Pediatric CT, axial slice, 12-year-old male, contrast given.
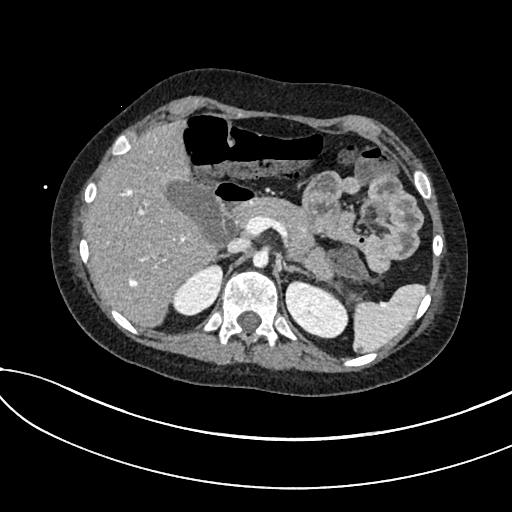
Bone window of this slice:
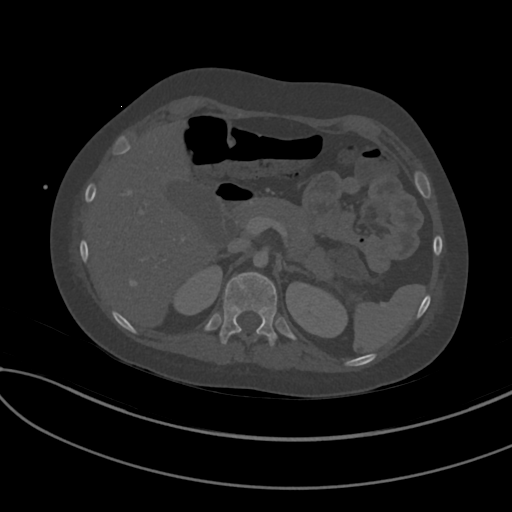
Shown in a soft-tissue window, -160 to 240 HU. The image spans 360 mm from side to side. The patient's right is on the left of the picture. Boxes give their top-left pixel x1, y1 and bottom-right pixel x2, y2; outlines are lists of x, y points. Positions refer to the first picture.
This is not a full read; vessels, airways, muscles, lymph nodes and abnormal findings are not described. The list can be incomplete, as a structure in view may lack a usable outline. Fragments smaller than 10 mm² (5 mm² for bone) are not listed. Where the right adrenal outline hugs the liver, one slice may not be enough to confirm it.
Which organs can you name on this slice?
Spinal canal, liver, gallbladder, spleen, pancreas, duodenum, small intestine, large intestine, right adrenal gland, left adrenal gland, right kidney and left kidney.
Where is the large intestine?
Outline [206, 112, 223, 114, 231, 124, 272, 136, 298, 137, 321, 133, 323, 149, 301, 179, 223, 177, 211, 190, 191, 179, 190, 160, 183, 138, 188, 117]; x1=326 y1=245 x2=368 y2=280; outline [350, 143, 361, 149, 368, 149, 374, 146, 380, 148, 394, 159, 398, 167, 398, 172, 395, 173, 389, 171, 380, 174, 369, 180, 366, 185, 361, 185, 355, 177, 356, 167, 354, 164, 352, 163, 342, 166, 336, 161, 336, 156, 340, 149].
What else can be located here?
- Spinal canal: x1=237 y1=311 x2=260 y2=331
- Liver: outline [177, 120, 186, 121, 181, 137, 187, 154, 189, 177, 170, 179, 163, 194, 176, 211, 198, 225, 206, 241, 219, 249, 208, 263, 174, 290, 161, 324, 147, 327, 130, 321, 101, 299, 92, 277, 85, 229, 89, 207, 96, 197, 102, 176, 113, 160, 129, 151, 145, 133]
- Gallbladder: outline [175, 179, 186, 179, 209, 190, 219, 205, 221, 215, 237, 226, 237, 235, 224, 245, 218, 245, 208, 240, 201, 226, 174, 207, 166, 197, 166, 186, 170, 181]
- Spleen: outline [411, 283, 424, 285, 425, 292, 408, 323, 393, 338, 377, 349, 362, 354, 356, 353, 352, 348, 352, 343, 354, 339, 354, 313, 357, 304, 360, 302, 387, 302, 399, 287]
- Pancreas: outline [262, 197, 278, 197, 302, 208, 309, 224, 309, 230, 322, 249, 325, 260, 333, 270, 333, 275, 329, 279, 316, 281, 316, 276, 302, 264, 306, 254, 299, 248, 293, 249, 290, 258, 286, 258, 289, 246, 288, 231, 284, 223, 273, 216, 257, 214, 250, 217, 244, 226, 249, 238, 243, 238, 239, 235, 237, 220, 241, 210, 250, 202]; x1=346 y1=291 x2=363 y2=312
- Duodenum: outline [223, 181, 230, 181, 248, 187, 252, 189, 256, 194, 251, 201, 245, 203, 241, 207, 237, 217, 234, 220, 229, 220, 226, 218, 223, 214, 222, 206, 214, 194, 215, 187, 220, 182]; x1=292 y1=250 x2=304 y2=261
- Small intestine: outline [325, 171, 335, 171, 342, 180, 350, 176, 358, 183, 357, 193, 343, 192, 340, 195, 340, 206, 354, 212, 356, 220, 361, 216, 360, 205, 369, 183, 383, 175, 397, 176, 403, 189, 416, 199, 424, 215, 418, 231, 419, 244, 414, 253, 406, 259, 394, 259, 388, 270, 377, 273, 371, 270, 365, 255, 354, 245, 315, 233, 301, 208, 302, 197, 310, 178] with a hole [368, 211, 373, 211, 374, 221, 388, 227, 390, 232, 382, 238, 375, 234, 363, 236, 356, 233, 352, 229, 353, 222, 362, 223]
- Right adrenal gland: x1=215 y1=252 x2=231 y2=259
- Left adrenal gland: x1=282 y1=260 x2=311 y2=277
- Right kidney: x1=173 y1=264 x2=222 y2=315
- Left kidney: outline [294, 280, 308, 282, 328, 291, 344, 306, 348, 322, 339, 335, 332, 338, 314, 335, 303, 329, 295, 321, 285, 301, 288, 284]
- Skeleton: x1=80 y1=241 x2=88 y2=260; x1=85 y1=184 x2=95 y2=201; x1=113 y1=312 x2=134 y2=331; x1=115 y1=137 x2=129 y2=153; outline [246, 272, 256, 272, 273, 284, 276, 294, 273, 320, 275, 322, 280, 318, 283, 319, 294, 336, 293, 338, 283, 334, 274, 323, 272, 328, 276, 337, 271, 343, 264, 334, 256, 331, 262, 319, 252, 309, 245, 309, 237, 316, 236, 321, 240, 330, 232, 333, 225, 342, 222, 342, 220, 337, 221, 324, 213, 329, 206, 328, 208, 321, 215, 314, 221, 317, 224, 314, 224, 294, 228, 282, 235, 276]; x1=347 y1=354 x2=374 y2=365; x1=414 y1=173 x2=429 y2=196; x1=417 y1=296 x2=429 y2=316; x1=433 y1=236 x2=441 y2=254
- Outer skin contour: outline [200, 68, 237, 70, 282, 82, 356, 86, 390, 99, 414, 121, 449, 183, 467, 243, 467, 277, 459, 318, 448, 342, 429, 363, 398, 381, 363, 393, 337, 397, 310, 398, 245, 387, 189, 385, 125, 363, 102, 348, 78, 324, 58, 287, 50, 250, 52, 215, 62, 181, 86, 144, 121, 111, 162, 80]